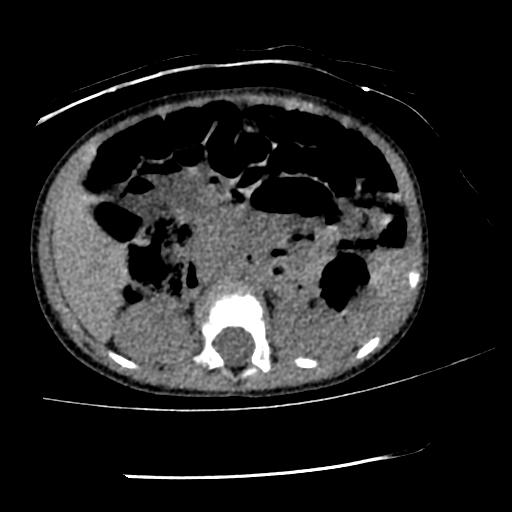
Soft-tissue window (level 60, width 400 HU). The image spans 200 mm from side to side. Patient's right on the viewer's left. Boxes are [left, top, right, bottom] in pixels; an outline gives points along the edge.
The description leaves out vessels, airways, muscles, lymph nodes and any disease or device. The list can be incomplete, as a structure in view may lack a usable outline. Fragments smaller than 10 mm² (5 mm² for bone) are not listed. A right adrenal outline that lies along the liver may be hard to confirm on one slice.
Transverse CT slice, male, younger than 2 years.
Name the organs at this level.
Spinal canal, liver, spleen, pancreas, duodenum, small intestine, large intestine, right kidney and left kidney.
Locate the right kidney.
Outline 146,303 175,306 185,310 190,316 189,339 175,356 167,360 153,363 135,361 119,352 111,343 114,326 123,312; about 5.9 cm² on this slice.
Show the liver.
Outline 86,156 88,159 78,185 87,215 101,234 122,250 117,300 110,334 105,342 88,333 64,297 51,246 56,204 71,173; about 11.3 cm² on this slice.
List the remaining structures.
- Spinal canal: [216, 327, 253, 366]
- Spleen: outline 406,253 408,255 407,281 401,304 394,316 384,326 375,331 363,332 355,329 349,322 352,312 388,268; about 3.8 cm² on this slice
- Pancreas: [191, 222, 236, 264]; about 2.3 cm² on this slice
- Duodenum: [184, 260, 203, 295]
- Small intestine: outline 216,98 237,103 243,120 271,143 289,139 300,146 333,151 336,160 355,178 356,194 360,198 369,201 400,198 402,201 403,209 394,213 377,231 359,234 352,247 339,247 321,265 313,286 315,304 312,307 276,303 253,281 226,270 225,264 238,241 236,229 226,221 209,221 196,229 183,215 161,204 149,214 133,237 118,244 96,226 88,213 80,180 93,150 101,142 153,114; about 52.3 cm² on this slice
- Large intestine: outline 159,207 174,212 194,228 189,257 182,268 182,286 191,298 190,306 186,308 164,301 147,300 121,307 119,300 126,246; outline 253,102 280,104 327,114 367,136 387,156 396,175 400,194 383,199 362,197 358,193 355,175 341,163 333,149 304,145 288,137 277,142 271,141 244,117 246,107; outline 401,212 407,220 408,237 405,248 345,317 340,318 322,307 316,300 315,289 323,266 338,250 353,249 360,236 378,233; about 24.7 cm² on this slice
- Left kidney: outline 285,307 328,312 336,317 351,334 354,340 353,347 346,355 332,361 317,360 292,351 282,343 275,328 276,315 280,309; about 4.9 cm² on this slice
- Skeleton: [110, 353, 135, 368]; outline 234,294 240,296 249,294 261,307 260,318 264,324 264,336 269,349 269,369 267,371 263,371 252,362 255,342 251,333 242,326 229,325 223,327 211,340 211,346 223,361 222,365 211,368 206,362 196,361 195,359 205,348 206,339 202,328 209,321 211,309 224,296; [295, 358, 316, 368]; [357, 337, 378, 357]; [409, 272, 418, 287]
- Outer skin contour: outline 246,86 285,88 334,102 376,128 401,153 419,189 427,232 427,281 417,314 399,342 374,365 344,383 319,391 267,399 178,399 125,387 79,361 56,336 42,311 30,261 32,220 40,191 68,149 109,118 166,96